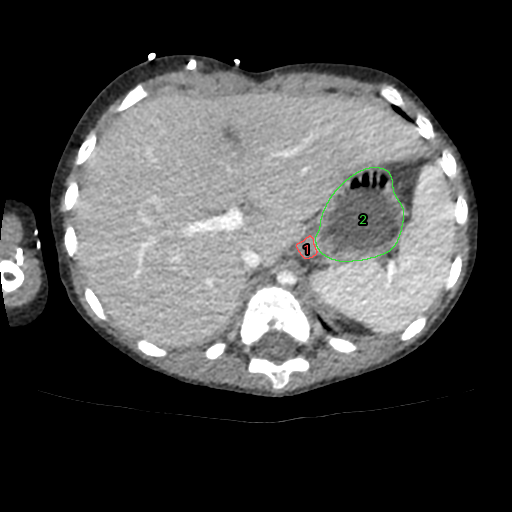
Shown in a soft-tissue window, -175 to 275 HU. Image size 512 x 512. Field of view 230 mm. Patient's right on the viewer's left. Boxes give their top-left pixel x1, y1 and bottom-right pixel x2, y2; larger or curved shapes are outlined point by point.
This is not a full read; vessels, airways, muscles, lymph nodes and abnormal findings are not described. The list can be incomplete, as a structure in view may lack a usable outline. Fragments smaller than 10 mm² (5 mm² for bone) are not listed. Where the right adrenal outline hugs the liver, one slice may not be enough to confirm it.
Pediatric CT, axial slice, 5-year-old male, IV contrast given.
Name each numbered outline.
1: pancreas
2: stomach
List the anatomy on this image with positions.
The spinal canal is at x1=257 y1=331 x2=292 y2=363. Liver at outline [244, 94, 333, 98, 374, 106, 411, 129, 432, 157, 382, 162, 358, 169, 334, 189, 318, 210, 301, 224, 298, 234, 285, 250, 267, 265, 261, 263, 255, 251, 244, 250, 241, 253, 245, 263, 244, 276, 237, 302, 224, 325, 211, 335, 190, 343, 170, 343, 134, 333, 118, 323, 104, 307, 82, 263, 77, 206, 92, 154, 120, 116, 149, 100, 161, 97, 213, 99]; 107.0 cm². Spleen at outline [427, 164, 442, 172, 451, 197, 454, 229, 449, 261, 434, 299, 402, 330, 380, 333, 330, 305, 315, 292, 309, 277, 317, 271, 361, 261, 375, 262, 386, 274, 396, 274, 400, 241, 410, 221, 416, 183, 421, 169]; 21.8 cm². The stomach is at outline [369, 167, 379, 167, 389, 172, 393, 191, 403, 208, 397, 242, 389, 251, 375, 257, 352, 261, 331, 259, 319, 251, 315, 242, 322, 212, 331, 195, 346, 179]; 12.7 cm². The pancreas is at x1=296 y1=235 x2=317 y2=258. Left adrenal gland at x1=307 y1=286 x2=333 y2=314. Bones: x1=1 y1=260 x2=24 y2=292; x1=64 y1=182 x2=78 y2=209; x1=64 y1=227 x2=77 y2=255; x1=76 y1=135 x2=95 y2=163; x1=85 y1=288 x2=105 y2=319; x1=118 y1=85 x2=146 y2=110; x1=138 y1=340 x2=165 y2=356; x1=206 y1=343 x2=224 y2=359; outline [274, 286, 289, 292, 299, 303, 300, 309, 309, 324, 307, 339, 300, 341, 282, 329, 274, 328, 265, 331, 255, 341, 249, 344, 244, 343, 240, 332, 244, 315, 252, 296, 262, 288]; outline [298, 357, 302, 358, 308, 363, 307, 369, 305, 371, 291, 372, 288, 376, 287, 382, 282, 387, 278, 388, 274, 387, 272, 380, 264, 373, 251, 372, 248, 369, 249, 364, 253, 358, 265, 359, 277, 366, 281, 365, 290, 359]; x1=329 y1=338 x2=355 y2=352; x1=382 y1=87 x2=403 y2=104; x1=402 y1=317 x2=425 y2=339; x1=414 y1=115 x2=433 y2=138; x1=438 y1=151 x2=456 y2=177; x1=444 y1=256 x2=461 y2=287; x1=454 y1=195 x2=467 y2=223. Skin surface at outline [162, 55, 204, 56, 257, 70, 301, 63, 364, 66, 398, 79, 426, 105, 459, 150, 471, 179, 477, 206, 476, 251, 470, 275, 447, 316, 426, 340, 399, 359, 366, 373, 294, 395, 262, 396, 196, 385, 146, 367, 105, 340, 57, 288, 31, 320, 19, 322, 8, 314, 1, 304, 1, 212, 13, 204, 20, 204, 42, 213, 48, 204, 63, 151, 93, 100, 127, 70, 146, 59].